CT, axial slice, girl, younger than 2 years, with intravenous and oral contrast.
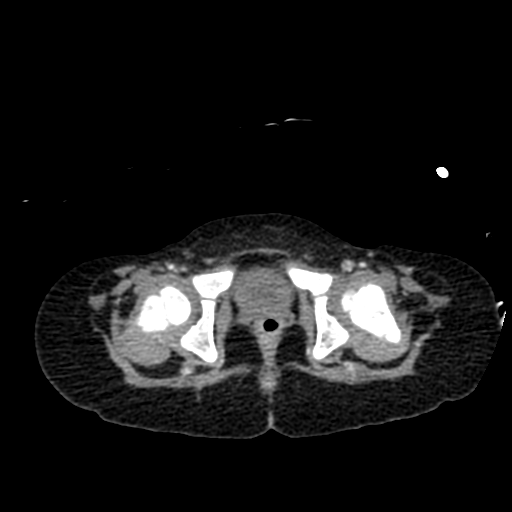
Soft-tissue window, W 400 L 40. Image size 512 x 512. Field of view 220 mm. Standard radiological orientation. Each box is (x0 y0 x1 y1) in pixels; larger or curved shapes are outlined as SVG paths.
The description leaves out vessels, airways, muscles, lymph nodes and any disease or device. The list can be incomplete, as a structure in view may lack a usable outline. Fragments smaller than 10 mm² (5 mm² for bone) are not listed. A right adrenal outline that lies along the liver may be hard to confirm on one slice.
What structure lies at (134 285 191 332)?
Right femoral head.
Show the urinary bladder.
At (233 270 291 313); 3.8 cm².
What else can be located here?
Rectum: (252 316 287 366); 2.2 cm²
Left femoral head: (340 282 401 342); 4.3 cm²
Other bones: outline M202 300H212L214 302L212 336L217 356L212 362L206 361L198 354L183 347L181 344L182 337L192 326H194L199 321L203 315L201 302Z; (193 272 232 298); outline M292 268L305 272L327 274L331 277V282L326 292V312L333 317L348 334L347 339L343 343L319 359L313 355L318 333L315 317V296L309 289L301 288L293 282L289 274Z
Skin surface: outline M254 213L293 215L355 244L436 252L457 258L474 268L491 286L500 308L498 334L474 386L453 401L405 419L316 436L265 434L237 439L197 437L119 425L73 404L53 387L38 361L34 330L45 295L62 275L95 258L148 252L207 222Z